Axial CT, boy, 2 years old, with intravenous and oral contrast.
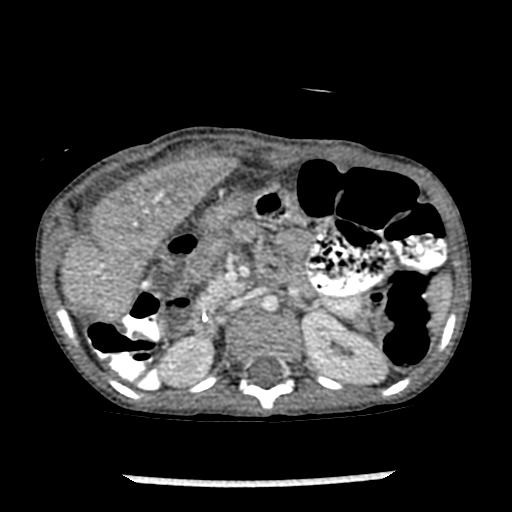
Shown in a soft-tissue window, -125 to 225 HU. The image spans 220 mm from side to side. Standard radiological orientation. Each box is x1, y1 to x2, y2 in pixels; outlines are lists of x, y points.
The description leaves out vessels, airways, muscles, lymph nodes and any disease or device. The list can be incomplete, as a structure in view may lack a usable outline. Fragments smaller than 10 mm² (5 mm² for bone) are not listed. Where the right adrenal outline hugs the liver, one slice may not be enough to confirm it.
Anatomy:
| Label | Position |
|---|---|
| Liver | outline [224, 156, 236, 157, 239, 161, 166, 233, 124, 310, 111, 319, 80, 319, 76, 316, 64, 298, 62, 266, 70, 244, 89, 219, 94, 206, 120, 184, 154, 168, 195, 158]; 24.5 cm² |
| Large intestine | outline [153, 268, 155, 289, 165, 298, 160, 327, 168, 341, 156, 365, 162, 386, 157, 391, 147, 391, 111, 372, 89, 346, 85, 330, 86, 325, 94, 320, 112, 322, 120, 318, 136, 297, 144, 277]; outline [309, 156, 327, 156, 401, 171, 419, 183, 443, 217, 449, 265, 447, 270, 432, 279, 427, 289, 432, 309, 429, 327, 432, 345, 426, 360, 410, 371, 399, 372, 389, 364, 380, 348, 369, 304, 364, 297, 323, 294, 310, 285, 304, 267, 313, 242, 309, 229, 261, 223, 250, 215, 250, 196, 290, 172, 299, 161]; 53.8 cm² |
| Small intestine | outline [197, 226, 203, 227, 203, 237, 198, 288, 193, 302, 195, 309, 191, 316, 190, 329, 179, 337, 169, 338, 162, 326, 167, 298, 156, 287, 157, 268, 152, 258, 168, 238]; outline [247, 218, 257, 225, 308, 232, 311, 241, 301, 265, 309, 287, 327, 298, 359, 298, 365, 302, 368, 316, 359, 321, 347, 322, 312, 301, 286, 283, 290, 271, 288, 259, 272, 251, 245, 246, 234, 248, 224, 256, 221, 273, 214, 274, 212, 266, 218, 236, 234, 222]; 15.3 cm² |
| Right kidney | outline [187, 336, 202, 336, 207, 338, 213, 346, 213, 360, 207, 373, 196, 383, 185, 388, 171, 387, 166, 385, 160, 377, 158, 370, 160, 359, 176, 340]; 4.2 cm² |
| Duodenum | x1=193 y1=310 x2=216 y2=336; outline [217, 207, 230, 215, 232, 217, 232, 220, 217, 233, 213, 245, 211, 264, 209, 269, 205, 270, 202, 267, 202, 252, 205, 237, 204, 223, 212, 210]; outline [260, 256, 271, 256, 283, 260, 287, 267, 287, 272, 284, 279, 276, 283, 268, 283, 261, 279, 256, 273, 255, 269, 256, 262]; 4.0 cm² |
| Pancreas | outline [215, 278, 218, 278, 224, 282, 229, 283, 241, 283, 244, 286, 244, 290, 242, 293, 238, 295, 225, 298, 211, 309, 203, 310, 198, 308, 195, 305, 196, 300]; 1.6 cm² |
| Stomach | outline [235, 187, 239, 188, 245, 194, 246, 197, 246, 212, 243, 217, 234, 216, 222, 207, 222, 202, 224, 198, 230, 190]; 1.1 cm² |
| Spinal canal | outline [262, 357, 275, 359, 280, 364, 281, 374, 279, 378, 272, 383, 258, 383, 251, 376, 251, 364, 253, 360] |
| Left kidney | outline [317, 310, 332, 316, 346, 329, 362, 335, 371, 342, 383, 356, 388, 367, 384, 380, 359, 387, 332, 379, 316, 370, 305, 346, 301, 319, 306, 313]; 7.8 cm² |
| Spleen | x1=355 y1=321 x2=369 y2=331; outline [444, 272, 449, 272, 452, 276, 452, 296, 444, 323, 439, 333, 435, 336, 432, 331, 434, 311, 428, 293, 433, 281]; 2.2 cm² |
| Bones | x1=57 y1=310 x2=73 y2=337; x1=111 y1=381 x2=138 y2=398; x1=192 y1=377 x2=215 y2=391; outline [243, 380, 245, 381, 247, 386, 253, 385, 263, 390, 269, 390, 280, 384, 285, 384, 288, 381, 291, 381, 292, 385, 291, 390, 289, 392, 281, 393, 273, 400, 271, 403, 271, 407, 264, 407, 256, 396, 245, 393, 240, 387]; x1=318 y1=376 x2=340 y2=389; x1=384 y1=380 x2=407 y2=395; x1=441 y1=316 x2=454 y2=347 |
| Skin surface | outline [192, 126, 229, 126, 291, 138, 345, 140, 414, 162, 443, 185, 457, 209, 467, 238, 471, 260, 471, 297, 465, 326, 451, 358, 420, 393, 399, 403, 339, 417, 252, 419, 213, 414, 174, 419, 116, 405, 103, 397, 76, 370, 48, 324, 38, 293, 34, 248, 42, 215, 52, 199, 71, 180, 99, 160] |